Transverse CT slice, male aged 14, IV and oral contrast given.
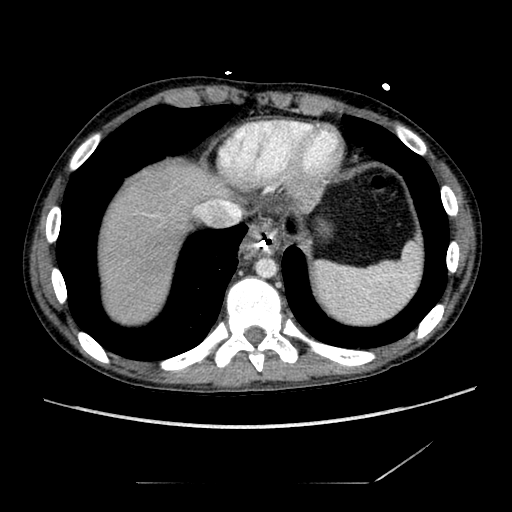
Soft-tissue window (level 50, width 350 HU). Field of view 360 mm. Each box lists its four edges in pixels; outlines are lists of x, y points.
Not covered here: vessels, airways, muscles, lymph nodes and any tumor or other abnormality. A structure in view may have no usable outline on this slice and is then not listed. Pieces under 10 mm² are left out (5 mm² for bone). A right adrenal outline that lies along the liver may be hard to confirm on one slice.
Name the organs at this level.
Right lung, liver, heart, esophagus, vertebral canal, left lung, spleen, stomach and large bowel.
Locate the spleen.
Outline (408, 240) (414, 241) (421, 250) (420, 277) (410, 299) (395, 314) (379, 323) (359, 325) (344, 323) (325, 309) (315, 288) (314, 260) (325, 259) (335, 264) (365, 269) (384, 261) (399, 261).
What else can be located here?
- Right lung: outline (222, 105) (232, 108) (231, 116) (200, 141) (174, 153) (165, 153) (121, 178) (103, 208) (95, 234) (95, 277) (101, 311) (118, 328) (141, 330) (153, 324) (168, 307) (178, 262) (188, 239) (198, 232) (245, 225) (246, 230) (235, 252) (235, 270) (225, 286) (217, 316) (196, 345) (170, 357) (134, 359) (116, 353) (83, 329) (70, 310) (68, 288) (56, 252) (68, 183) (94, 151) (137, 114) (153, 106) (201, 108)
- Liver: outline (174, 162) (189, 162) (201, 167) (235, 191) (241, 197) (241, 203) (215, 196) (196, 203) (192, 213) (200, 222) (189, 229) (179, 243) (162, 306) (145, 322) (119, 323) (108, 314) (102, 296) (98, 239) (104, 216) (115, 195) (125, 185); outline (319, 188) (325, 189) (315, 206) (308, 213) (301, 212) (294, 202) (294, 196)
- Heart: outline (261, 119) (324, 123) (336, 129) (344, 147) (328, 182) (296, 194) (273, 185) (247, 193) (232, 188) (216, 166) (218, 148) (234, 128)
- Esophagus: left=240, top=220, right=286, bottom=260
- Vertebral canal: left=246, top=327, right=264, bottom=343
- Left lung: outline (345, 116) (384, 128) (423, 159) (437, 183) (447, 219) (445, 286) (439, 298) (404, 335) (372, 347) (333, 345) (315, 337) (294, 314) (282, 274) (284, 253) (290, 247) (296, 248) (303, 257) (307, 285) (315, 305) (332, 322) (348, 328) (377, 328) (393, 320) (408, 307) (422, 285) (426, 269) (426, 239) (412, 192) (395, 167) (350, 138) (343, 121)
- Stomach: left=313, top=215, right=334, bottom=241
- Large bowel: left=367, top=172, right=386, bottom=191
- Bone: left=46, top=207, right=60, bottom=241; left=51, top=269, right=66, bottom=302; outline (96, 135) (99, 138) (92, 152) (77, 167) (72, 168) (71, 162) (75, 153) (83, 144); outline (80, 333) (88, 335) (101, 347) (106, 355) (106, 362) (96, 359) (81, 346) (78, 338) (78, 335); outline (221, 323) (223, 323) (225, 327) (227, 336) (216, 342) (199, 361) (196, 361) (178, 370) (167, 370) (162, 367) (162, 363) (164, 361) (187, 352) (198, 346); outline (251, 278) (264, 282) (278, 296) (281, 316) (278, 333) (295, 350) (297, 357) (292, 363) (284, 361) (273, 349) (258, 349) (267, 333) (264, 328) (255, 324) (248, 326) (243, 332) (244, 337) (253, 347) (251, 351) (243, 349) (237, 351) (222, 367) (216, 362) (216, 353) (232, 335) (228, 312) (230, 290) (239, 282); left=249, top=353, right=263, bottom=371; outline (288, 320) (304, 337) (312, 342) (346, 350) (368, 352) (372, 354) (373, 357) (369, 361) (359, 365) (348, 366) (340, 364) (316, 352) (311, 344) (301, 337) (285, 333) (284, 329) (286, 326) (286, 322); outline (399, 129) (407, 130) (415, 135) (423, 143) (425, 151) (423, 153) (418, 153) (410, 148) (400, 138) (398, 134); outline (437, 305) (441, 305) (443, 307) (443, 313) (440, 320) (424, 336) (418, 337) (418, 329) (420, 323); left=441, top=186, right=457, bottom=214; left=446, top=242, right=459, bottom=271
- Body surface (skin): outline (182, 76) (211, 76) (246, 82) (301, 82) (351, 90) (384, 102) (424, 130) (463, 174) (475, 197) (481, 220) (481, 258) (477, 276) (461, 313) (448, 331) (421, 355) (381, 375) (299, 391) (205, 395) (153, 391) (108, 379) (68, 354) (40, 322) (24, 285) (24, 240) (38, 194) (62, 152) (102, 108) (134, 88)